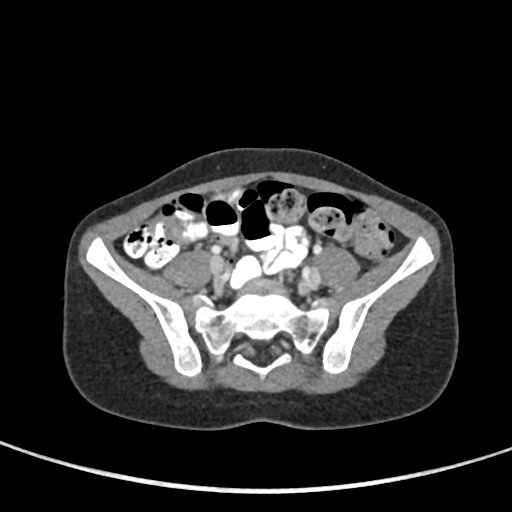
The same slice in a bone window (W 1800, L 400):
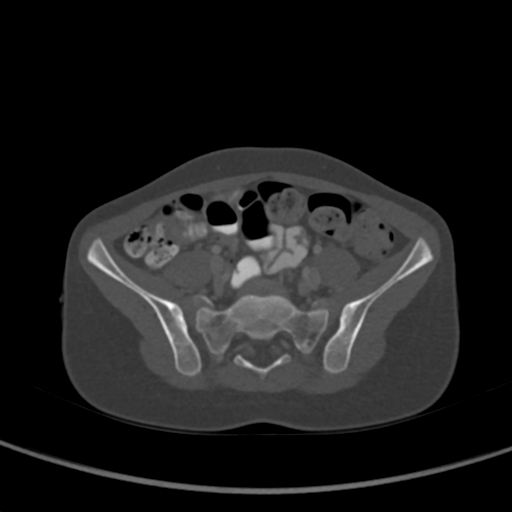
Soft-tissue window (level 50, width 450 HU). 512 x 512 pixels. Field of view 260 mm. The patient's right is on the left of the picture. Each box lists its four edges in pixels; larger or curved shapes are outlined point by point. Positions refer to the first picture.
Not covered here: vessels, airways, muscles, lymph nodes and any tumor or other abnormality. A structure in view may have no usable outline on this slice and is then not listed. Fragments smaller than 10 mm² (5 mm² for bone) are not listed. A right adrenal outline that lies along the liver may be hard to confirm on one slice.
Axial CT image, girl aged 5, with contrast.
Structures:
- Large bowel: outline (188, 191) (202, 194) (205, 198) (205, 206) (201, 217) (186, 219) (179, 224) (181, 244) (175, 256) (159, 269) (149, 268) (140, 257) (130, 257) (124, 249) (124, 240) (128, 233) (144, 220) (155, 215) (164, 202); left=210, top=234, right=230, bottom=243; left=226, top=255, right=235, bottom=266; outline (262, 179) (289, 182) (303, 194) (315, 190) (334, 190) (360, 199) (394, 231) (395, 242) (391, 251) (378, 260) (361, 257) (355, 252) (350, 239) (337, 241) (310, 227) (306, 213) (294, 222) (272, 220) (255, 185)
- Small bowel: outline (250, 186) (263, 202) (272, 222) (283, 226) (302, 225) (310, 245) (307, 255) (297, 267) (252, 277) (234, 289) (229, 281) (236, 262) (244, 255) (259, 254) (241, 240) (233, 252) (230, 250) (232, 237) (213, 231) (186, 245) (180, 226) (184, 222) (201, 219) (214, 195)
- Bone: outline (96, 238) (100, 238) (118, 267) (133, 282) (150, 293) (175, 302) (181, 308) (187, 325) (187, 332) (197, 348) (201, 362) (200, 370) (195, 375) (185, 375) (176, 369) (171, 346) (153, 308) (139, 294) (87, 260) (88, 249); outline (246, 294) (277, 294) (302, 312) (325, 308) (328, 311) (325, 329) (308, 353) (297, 348) (290, 333) (283, 329) (269, 338) (254, 338) (244, 331) (237, 331) (221, 354) (212, 353) (202, 333) (196, 329) (196, 312) (203, 306) (218, 312) (223, 311); outline (284, 354) (287, 354) (289, 356) (289, 361) (273, 367) (263, 376) (252, 369) (238, 365) (234, 362) (234, 358) (237, 355) (240, 355) (253, 365) (259, 368) (265, 368); outline (419, 237) (422, 237) (429, 246) (433, 259) (398, 280) (373, 301) (367, 309) (355, 338) (346, 368) (337, 373) (327, 371) (323, 363) (324, 348) (339, 327) (342, 308) (348, 302) (375, 291) (385, 283) (404, 262)
- Body surface (skin): outline (244, 147) (298, 148) (325, 154) (418, 200) (442, 219) (453, 248) (458, 350) (445, 389) (425, 409) (397, 421) (343, 431) (309, 431) (254, 423) (217, 431) (175, 432) (146, 427) (110, 415) (91, 404) (76, 389) (68, 375) (62, 351) (62, 289) (69, 243) (79, 223) (100, 206) (194, 158)